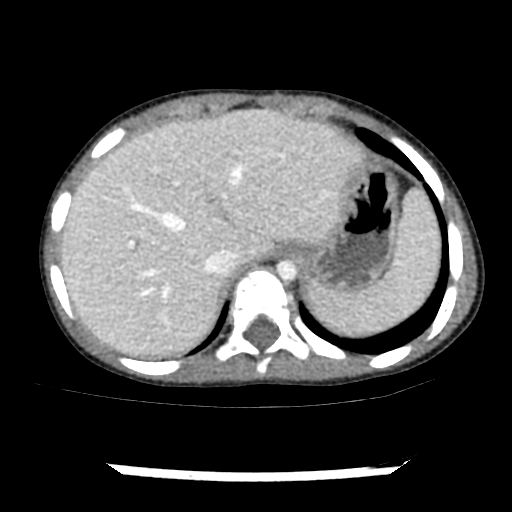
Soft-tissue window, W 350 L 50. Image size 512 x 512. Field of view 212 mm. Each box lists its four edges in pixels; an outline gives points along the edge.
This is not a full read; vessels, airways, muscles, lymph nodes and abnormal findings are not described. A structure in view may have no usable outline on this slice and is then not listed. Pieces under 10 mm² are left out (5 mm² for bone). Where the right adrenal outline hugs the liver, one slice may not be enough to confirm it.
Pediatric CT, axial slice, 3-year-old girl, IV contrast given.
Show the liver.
Outline (252, 109) (272, 110) (322, 122) (361, 145) (364, 160) (347, 184) (334, 226) (323, 240) (284, 239) (270, 255) (244, 263) (225, 287) (212, 328) (184, 353) (165, 359) (145, 359) (113, 349) (81, 322) (64, 278) (62, 233) (76, 188) (115, 149) (149, 129) (179, 120).
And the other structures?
- Spinal canal: left=243, top=316, right=280, bottom=348
- Left lung: left=304, top=312, right=321, bottom=332; outline (361, 129) (372, 132) (376, 136) (378, 136) (398, 150) (413, 165) (417, 173) (416, 174) (407, 169) (393, 157) (371, 147) (358, 134) (358, 131); outline (445, 257) (446, 277) (443, 294) (433, 318) (426, 327) (420, 333) (408, 339) (404, 343) (384, 351) (369, 351) (364, 346) (360, 349) (358, 348) (359, 343) (362, 341) (381, 336) (401, 326) (413, 318) (428, 303) (440, 280) (442, 267) (444, 265) (443, 260)
- Esophagus: left=276, top=241, right=311, bottom=257
- Spleen: outline (415, 187) (422, 189) (427, 196) (440, 236) (437, 274) (427, 296) (408, 316) (381, 331) (349, 336) (330, 329) (308, 307) (303, 294) (304, 285) (312, 281) (346, 291) (362, 291) (374, 285) (391, 263) (402, 201)
- Stomach: outline (369, 161) (386, 166) (395, 182) (397, 217) (391, 255) (384, 271) (369, 286) (360, 289) (331, 286) (316, 279) (310, 270) (314, 247) (325, 242) (334, 231) (348, 188)
- Bones: left=50, top=266, right=71, bottom=316; left=51, top=193, right=70, bottom=230; left=92, top=129, right=124, bottom=157; left=121, top=358, right=178, bottom=375; outline (254, 271) (268, 272) (281, 284) (287, 298) (287, 303) (281, 306) (289, 312) (289, 325) (308, 347) (304, 358) (281, 347) (275, 351) (267, 351) (281, 332) (273, 319) (263, 312) (256, 314) (241, 332) (243, 339) (251, 344) (257, 353) (241, 351) (225, 359) (218, 357) (218, 351) (229, 342) (234, 330) (233, 311) (238, 284); outline (296, 318) (299, 318) (304, 326) (316, 336) (339, 349) (343, 353) (344, 357) (331, 358) (316, 353) (296, 326); left=370, top=346, right=410, bottom=367; outline (394, 138) (410, 146) (435, 172) (441, 183) (443, 190) (443, 198) (441, 200) (413, 162) (393, 141); outline (451, 287) (454, 287) (456, 290) (456, 298) (450, 316) (444, 326) (434, 336) (429, 338) (428, 337) (432, 331) (434, 321) (442, 304) (446, 291); left=448, top=223, right=462, bottom=279
- Skin surface: outline (200, 88) (283, 88) (330, 92) (376, 110) (420, 142) (455, 184) (473, 223) (482, 253) (483, 292) (477, 311) (466, 328) (443, 350) (415, 367) (374, 379) (326, 387) (160, 387) (112, 373) (81, 354) (56, 322) (40, 276) (40, 231) (51, 194) (77, 153) (110, 120) (150, 99)